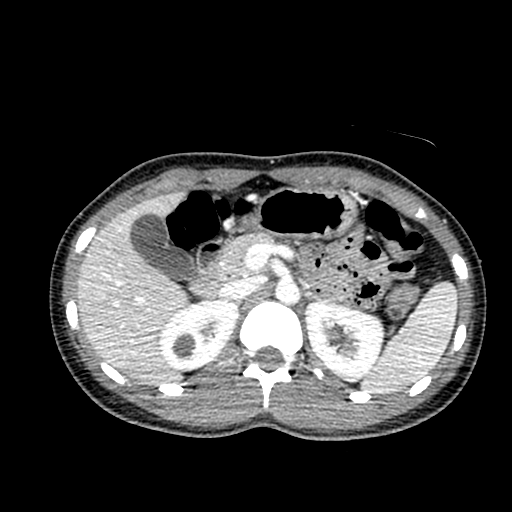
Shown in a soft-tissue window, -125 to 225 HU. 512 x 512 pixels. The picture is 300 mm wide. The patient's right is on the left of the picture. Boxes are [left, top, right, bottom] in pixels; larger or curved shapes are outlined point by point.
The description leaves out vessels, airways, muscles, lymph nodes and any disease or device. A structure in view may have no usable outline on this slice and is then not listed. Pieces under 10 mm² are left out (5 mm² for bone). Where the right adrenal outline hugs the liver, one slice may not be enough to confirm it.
Transverse CT slice, female aged 13, with intravenous contrast.
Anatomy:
Spinal canal at [255, 346, 283, 372]. The liver is at outline 178,192 186,194 166,216 144,213 132,221 129,232 130,244 137,255 181,287 189,300 165,321 157,340 163,361 184,378 179,382 148,385 119,371 91,344 79,311 78,275 91,243 108,223 147,200; [225, 188, 245, 193]. Gallbladder at outline 150,213 158,215 162,220 165,226 167,242 171,246 181,248 193,259 195,274 189,281 177,281 171,278 147,262 134,247 131,240 132,225 141,216. The spleen is at outline 443,281 454,284 457,307 449,340 439,360 421,379 404,389 389,393 365,392 360,384 391,338 404,325 429,289. Stomach at outline 282,187 327,189 346,194 354,201 356,207 353,227 347,233 329,239 284,237 266,231 245,229 244,222 262,199. Pancreas at outline 256,232 264,232 270,235 273,239 271,241 255,242 247,247 243,257 243,263 246,267 252,270 252,273 246,277 239,277 227,281 221,286 219,291 208,287 202,280 202,271 210,263 219,260 224,250 225,240; [386, 324, 396, 337]. Duodenum: outline 210,240 221,241 223,247 222,252 216,260 208,263 201,270 200,276 202,283 207,288 217,292 218,296 215,299 205,299 199,297 193,294 186,287 186,285 196,276 195,262 198,249 201,245. Small intestine: outline 358,221 365,225 363,238 377,243 392,262 410,260 416,267 415,278 395,279 383,297 376,300 377,305 371,312 320,299 296,271 296,255 302,244 314,241 326,244 337,240 348,234. Large intestine: outline 194,189 214,189 220,195 228,197 232,203 237,197 240,197 254,205 248,215 237,217 232,213 229,217 222,219 218,234 189,252 170,244 164,219; outline 371,198 378,198 391,205 403,216 409,225 423,233 425,249 420,256 414,259 404,259 399,262 394,261 389,256 381,239 368,228 364,220 363,211; [383, 281, 420, 322]. Left adrenal gland at [301, 282, 317, 300]. The right kidney is at outline 218,299 228,299 234,302 238,309 235,325 220,352 197,369 179,370 172,367 164,359 160,350 160,338 166,323 192,304. Left kidney: outline 318,301 372,314 381,321 383,338 379,354 372,367 359,381 349,382 339,378 313,351 308,340 304,316 307,305. Bones: [66, 301, 77, 328]; [76, 227, 95, 252]; [101, 362, 124, 384]; [159, 383, 183, 396]; outline 265,301 280,303 289,308 297,317 302,335 301,346 289,362 287,372 291,379 288,382 277,381 274,383 266,407 259,380 255,377 246,377 243,372 251,363 255,363 264,372 271,373 279,367 283,367 286,360 282,352 272,345 262,346 256,349 253,355 250,355 245,352 249,350 240,339 240,330 248,313; [314, 368, 323, 378]; [349, 391, 370, 403]; [409, 376, 430, 395]; [416, 208, 425, 217]; [452, 254, 467, 279]; [453, 325, 466, 350]. Skin surface at outline 336,150 374,158 406,176 436,198 459,221 475,247 485,279 485,332 475,367 451,403 418,425 386,435 345,440 307,439 281,428 263,426 223,436 188,436 133,425 99,407 66,368 50,324 48,293 52,261 72,219 121,174 157,156 175,152 233,152 272,157.